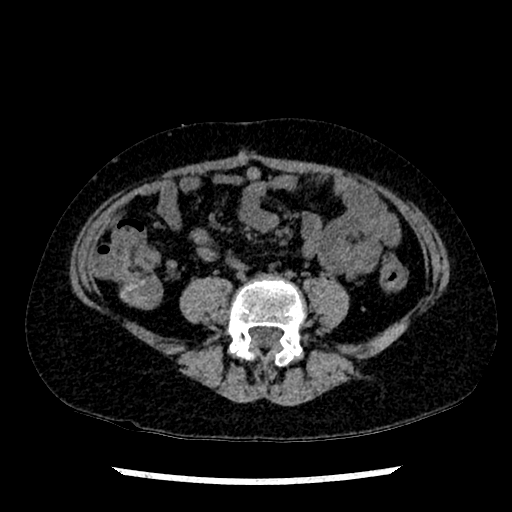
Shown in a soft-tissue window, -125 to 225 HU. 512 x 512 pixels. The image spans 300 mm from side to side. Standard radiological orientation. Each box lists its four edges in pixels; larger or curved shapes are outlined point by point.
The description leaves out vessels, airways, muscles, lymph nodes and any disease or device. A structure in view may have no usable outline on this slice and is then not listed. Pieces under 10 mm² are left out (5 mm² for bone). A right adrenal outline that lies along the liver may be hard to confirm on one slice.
Axial CT, boy, 10 years old.
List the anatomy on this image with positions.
Large intestine at outline (123, 218) (135, 218) (141, 221) (146, 229) (145, 240) (133, 250) (132, 255) (139, 268) (153, 273) (161, 283) (163, 291) (161, 301) (151, 309) (126, 304) (121, 299) (118, 285) (114, 281) (100, 279) (92, 273) (92, 257) (96, 246) (110, 241) (113, 227); left=379, top=252, right=408, bottom=292. Small intestine at left=107, top=210, right=126, bottom=230; left=134, top=244, right=160, bottom=269; outline (189, 176) (198, 176) (201, 180) (201, 185) (198, 188) (190, 191) (177, 191) (175, 197) (175, 206) (179, 213) (182, 225) (178, 229) (173, 229) (157, 211) (156, 208) (158, 205) (159, 194) (155, 192) (150, 195) (141, 195) (139, 191) (142, 187) (152, 182) (166, 180) (177, 183) (182, 178); left=188, top=227, right=219, bottom=262; left=211, top=172, right=244, bottom=184; left=225, top=250, right=251, bottom=270; outline (280, 174) (296, 175) (298, 177) (298, 183) (294, 189) (270, 187) (264, 192) (258, 206) (263, 210) (276, 214) (279, 217) (279, 223) (269, 231) (263, 233) (244, 223) (239, 218) (238, 209) (241, 194) (248, 184) (256, 181) (268, 180); outline (337, 175) (353, 178) (372, 188) (395, 215) (402, 233) (399, 244) (387, 247) (371, 271) (349, 281) (344, 275) (325, 269) (315, 257) (308, 259) (301, 251) (304, 211) (325, 221) (341, 215) (346, 209) (343, 201) (334, 195) (333, 179); left=306, top=175, right=329, bottom=184. Urinary bladder at left=246, top=167, right=260, bottom=179. Bones: outline (264, 280) (281, 280) (289, 284) (297, 293) (301, 304) (303, 317) (297, 328) (301, 351) (299, 355) (294, 355) (287, 363) (281, 365) (276, 363) (276, 354) (284, 349) (280, 342) (284, 330) (277, 325) (253, 325) (248, 329) (250, 341) (247, 350) (252, 354) (249, 358) (230, 350) (233, 341) (229, 331) (230, 315) (236, 298) (246, 286). Skin surface: outline (270, 118) (322, 120) (370, 136) (413, 164) (448, 201) (485, 270) (497, 315) (493, 348) (470, 393) (449, 409) (392, 429) (356, 437) (289, 442) (171, 437) (91, 417) (64, 404) (46, 385) (32, 362) (26, 342) (25, 317) (42, 254) (68, 205) (106, 163) (144, 138) (196, 122).